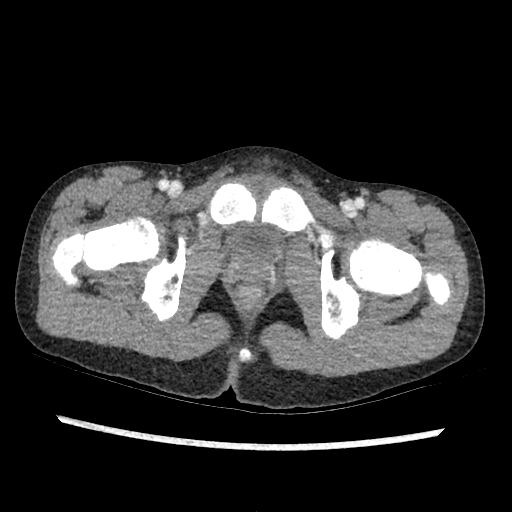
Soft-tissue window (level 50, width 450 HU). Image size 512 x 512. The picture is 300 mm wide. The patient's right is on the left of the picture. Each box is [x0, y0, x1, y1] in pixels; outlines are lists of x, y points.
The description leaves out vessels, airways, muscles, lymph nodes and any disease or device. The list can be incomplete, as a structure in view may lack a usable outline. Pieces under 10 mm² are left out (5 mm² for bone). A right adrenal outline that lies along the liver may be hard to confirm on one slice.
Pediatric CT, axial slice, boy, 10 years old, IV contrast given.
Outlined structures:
- Right proximal femur: outline 135,217 145,218 155,230 158,247 154,257 135,261 125,260 111,267 99,269 92,268 84,259 81,259 70,267 71,273 77,277 77,281 73,284 68,283 55,268 53,255 63,241 76,234 84,236
- Urinary bladder: outline 245,226 265,228 277,236 280,243 280,251 276,259 264,265 249,266 240,263 232,256 229,249 230,238 235,231
- Rectum: outline 243,282 254,282 259,284 263,288 263,293 260,299 248,311 244,310 240,306 235,296 235,289 237,285
- Prostate: outline 237,265 254,268 266,267 269,270 269,276 264,280 242,279 238,277 235,273 235,268
- Left proximal femur: outline 365,240 382,241 413,256 421,268 417,286 406,293 394,295 371,291 357,284 351,274 350,259 352,251; outline 429,272 432,274 440,274 445,279 448,285 448,297 442,303 438,303 430,293 425,279 425,275
- Other bones: outline 180,237 183,238 185,243 186,266 180,286 178,308 172,316 160,320 141,297 145,288 144,280 148,271 163,259 168,263 171,263 175,259 179,246 178,239; outline 228,183 240,184 250,192 256,203 256,212 252,221 244,219 229,224 221,224 212,218 210,213 212,198 218,189 224,184; [240, 349, 249, 358]; outline 281,187 290,188 295,191 301,197 311,214 313,221 308,222 303,229 290,232 276,224 262,221 261,213 263,203 274,189 279,189; outline 330,250 333,250 333,255 330,260 333,278 339,280 344,277 346,282 358,295 359,300 357,322 338,338 327,335 321,326 322,303 319,278 321,261 323,255; [320, 231, 331, 248]
- Skin surface: outline 247,146 287,150 337,176 360,182 405,186 427,192 449,204 473,236 483,274 483,322 470,350 429,377 366,399 330,407 275,410 247,405 230,395 211,399 173,395 85,369 44,353 29,341 16,314 16,275 32,212 54,182 66,173 90,164 123,160 182,164